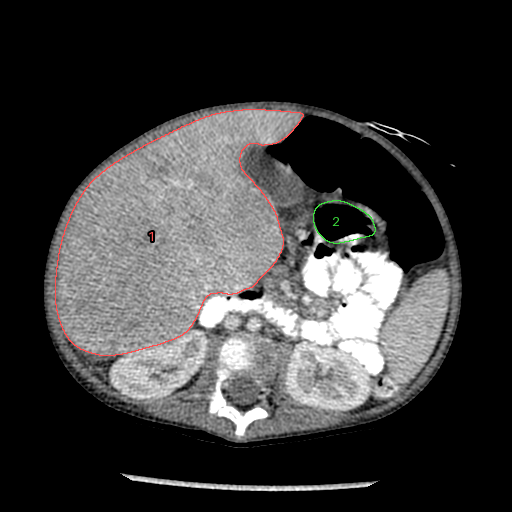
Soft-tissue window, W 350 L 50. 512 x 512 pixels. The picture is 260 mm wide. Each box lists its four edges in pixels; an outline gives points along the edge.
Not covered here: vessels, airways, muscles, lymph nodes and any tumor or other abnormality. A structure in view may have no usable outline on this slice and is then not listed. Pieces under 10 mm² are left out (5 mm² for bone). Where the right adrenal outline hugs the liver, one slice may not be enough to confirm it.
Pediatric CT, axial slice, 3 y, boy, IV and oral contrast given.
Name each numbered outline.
1: liver
2: stomach
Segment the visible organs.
Liver: outline (242, 109) (303, 114) (286, 137) (272, 144) (250, 143) (241, 151) (239, 158) (241, 168) (264, 194) (277, 216) (283, 245) (276, 261) (252, 287) (232, 294) (218, 292) (208, 295) (189, 329) (174, 339) (115, 355) (99, 355) (74, 345) (58, 318) (55, 276) (66, 224) (85, 188) (107, 167) (143, 145) (205, 116)
Right kidney: outline (193, 329) (202, 331) (207, 340) (207, 350) (199, 368) (179, 387) (165, 395) (139, 398) (122, 392) (112, 383) (110, 370) (118, 359) (169, 344)
Duodenum: outline (260, 285) (272, 297) (299, 314) (324, 322) (329, 331) (329, 339) (325, 342) (319, 342) (290, 337) (267, 318) (254, 313) (228, 314) (216, 327) (210, 329) (200, 325) (200, 314) (210, 297) (214, 295) (239, 295)
Gallbladder: outline (252, 145) (261, 148) (275, 163) (295, 178) (297, 183) (297, 194) (291, 202) (275, 202) (248, 173) (243, 165) (242, 156)
Large intestine: outline (308, 114) (354, 128) (384, 145) (404, 165) (426, 193) (441, 224) (445, 248) (438, 258) (407, 271) (402, 270) (389, 254) (387, 228) (373, 209) (343, 196) (337, 190) (321, 192) (311, 189) (269, 151) (269, 148) (286, 140); left=375, top=377, right=397, bottom=401
Left kidney: outline (303, 341) (345, 352) (357, 360) (371, 383) (371, 391) (365, 401) (351, 409) (328, 410) (308, 406) (294, 399) (286, 389) (286, 373) (295, 345)
Small intestine: outline (345, 250) (384, 257) (402, 274) (397, 295) (378, 329) (382, 367) (376, 374) (369, 373) (352, 353) (331, 344) (328, 304) (308, 292) (301, 281) (304, 257) (324, 258)
Stomach: left=313, top=200, right=375, bottom=243
Spleen: outline (440, 267) (449, 276) (449, 301) (443, 326) (425, 364) (408, 383) (400, 385) (387, 371) (387, 363) (380, 348) (381, 326) (407, 289) (422, 275)
Bones: outline (217, 387) (225, 401) (225, 404) (235, 409) (241, 416) (244, 416) (256, 407) (264, 410) (267, 413) (267, 415) (263, 418) (258, 418) (251, 421) (245, 426) (243, 434) (238, 435) (236, 433) (237, 425) (230, 418) (223, 415) (218, 415) (217, 411) (210, 411) (212, 398) (215, 395); left=221, top=340, right=247, bottom=368
Skin surface: outline (249, 101) (291, 102) (345, 122) (368, 124) (378, 129) (421, 180) (451, 237) (461, 271) (461, 303) (453, 339) (428, 384) (407, 404) (386, 417) (309, 435) (233, 442) (139, 419) (108, 407) (72, 377) (54, 348) (44, 314) (44, 270) (54, 229) (76, 187) (117, 149) (167, 120) (209, 106)